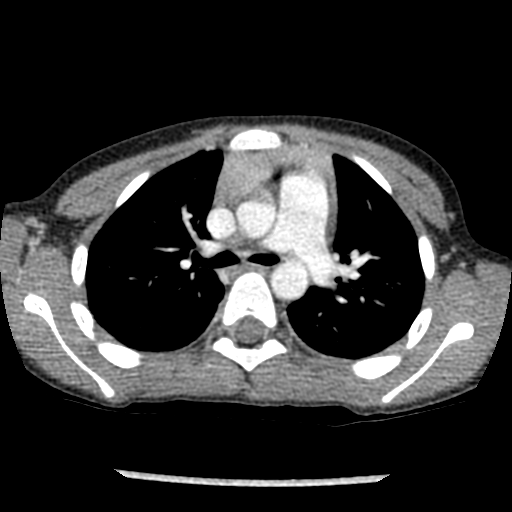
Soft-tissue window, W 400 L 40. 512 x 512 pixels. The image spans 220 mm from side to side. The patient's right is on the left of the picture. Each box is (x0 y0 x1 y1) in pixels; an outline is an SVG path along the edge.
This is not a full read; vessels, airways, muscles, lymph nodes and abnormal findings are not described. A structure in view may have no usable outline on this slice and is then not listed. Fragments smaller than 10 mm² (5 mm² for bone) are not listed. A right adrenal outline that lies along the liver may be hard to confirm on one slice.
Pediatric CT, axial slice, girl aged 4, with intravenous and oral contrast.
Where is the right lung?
Outline M203 151L220 152L221 166L205 216L203 236L195 229L188 206L184 203L180 208L181 222L193 246L179 261V267L188 271L195 252L205 259L221 252L231 253L232 263L213 269L223 286V295L204 329L185 345L163 350L131 347L102 326L90 308L86 285L90 247L110 217L147 181Z.
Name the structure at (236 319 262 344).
Spinal canal.
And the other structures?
- Thymus: outline M294 146L314 148L327 154L333 163L331 180H326L307 164L289 163L278 167L262 184L238 201L222 205L215 203L218 178L223 164L230 154Z
- Esophagus: (231 263 263 274)
- Left lung: outline M336 156L363 171L400 210L415 236L423 274L419 308L406 331L382 348L359 357L334 355L311 346L297 333L288 315L290 305L312 287L326 291L339 304H346L348 300L339 293V287L357 281L362 276L360 270L363 266L381 258L370 249L362 251L357 247L342 256L334 246L340 210L334 165Z
- Bones: outline M30 294L43 298L46 301L51 311L57 332L65 345L86 367L100 377L113 390V394L111 396L108 397L102 391L97 381L67 353L62 347L49 324L40 315L29 311L25 308L23 301Z; (71 246 87 284); (71 303 93 338); (99 343 137 367); outline M144 173H147V178L123 202L117 205L116 202L118 197L125 188L133 179Z; outline M221 338L229 339L233 345L238 349L250 350L259 349L268 340H275L283 346L285 350L259 362L250 370H248L237 361L229 358L214 349V344Z; (223 272 275 327); (230 129 279 149); outline M355 157L364 159L374 167L389 184L390 190L387 191L380 185L354 159Z; (354 356 399 379); outline M460 322L468 323L472 326L473 333L471 336L467 339L456 340L448 344L419 376L407 386L401 389L389 401H383L382 398L385 395L409 379L430 359L442 343L450 329Z; (407 309 431 348); (419 237 434 277)
- Skin surface: outline M254 114L320 115L362 122L411 142L445 170L456 188L472 233L486 246L509 256L511 263L510 305L489 359L468 390L401 416L363 415L327 407H254L201 402L145 404L112 410L66 394L39 379L28 368L1 305V212L43 190L84 157L126 138L197 118Z